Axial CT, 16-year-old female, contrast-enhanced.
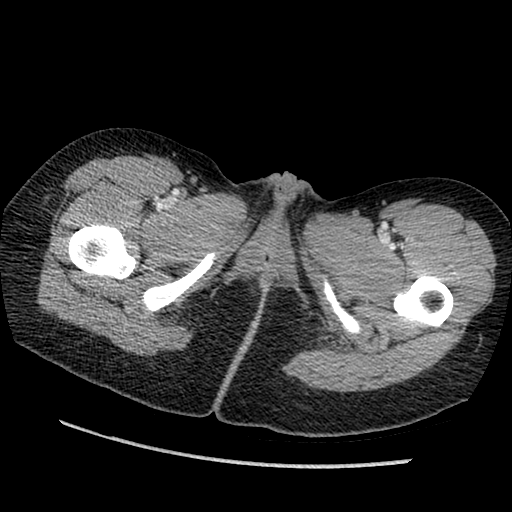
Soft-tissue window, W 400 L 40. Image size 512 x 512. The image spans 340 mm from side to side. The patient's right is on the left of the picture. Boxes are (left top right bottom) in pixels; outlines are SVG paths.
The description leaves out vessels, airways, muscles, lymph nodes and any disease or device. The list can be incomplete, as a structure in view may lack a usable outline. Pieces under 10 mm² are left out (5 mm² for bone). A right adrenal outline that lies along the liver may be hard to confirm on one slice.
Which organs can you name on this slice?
Right proximal femur and left proximal femur.
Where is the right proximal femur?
Outline M87 227H112L121 234L123 248L134 260L133 268L127 276L117 278L108 274L90 272L75 264L69 251L70 241L77 231Z.
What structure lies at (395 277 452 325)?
Left proximal femur.
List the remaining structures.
Other bones: outline M208 254L213 255L212 262L209 268L190 286L175 299L158 309L151 310L148 308L144 302V293L147 290L155 286L169 284L182 278L187 275Z; outline M325 284H328L330 287L338 305L356 321L359 327L356 331H349L334 311L331 303L326 296L324 290Z; (409 317 413 321)
Outer skin contour: outline M108 128H136L165 136L204 154L232 180L245 181L275 173L292 174L326 198L350 196L395 180L429 177L456 180L482 192L510 221V296L491 354L471 392L456 405L406 427L349 437H298L229 425L212 417H186L157 411L88 383L26 349L14 336L1 296V215L17 191L52 155L82 136Z